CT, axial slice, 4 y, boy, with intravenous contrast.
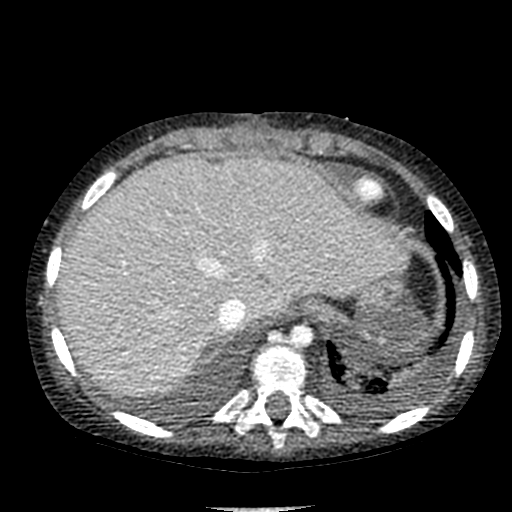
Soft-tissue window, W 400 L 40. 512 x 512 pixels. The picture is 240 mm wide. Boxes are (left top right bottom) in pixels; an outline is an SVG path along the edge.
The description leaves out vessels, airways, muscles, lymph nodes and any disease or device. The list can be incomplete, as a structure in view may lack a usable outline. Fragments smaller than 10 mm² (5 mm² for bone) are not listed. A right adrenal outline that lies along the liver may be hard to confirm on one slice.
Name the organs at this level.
Liver, spinal canal, esophagus, heart, spleen, stomach and left lung.
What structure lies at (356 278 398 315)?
Stomach.
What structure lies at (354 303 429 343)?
Spleen.
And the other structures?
Liver: outline M244 158L289 160L307 166L358 214L401 242L408 250L404 262L393 273L375 277L349 294H301L293 298L281 313L216 336L205 347L186 379L168 393L140 397L101 387L85 373L74 357L58 313L60 268L76 230L108 194L156 166L179 159L221 162Z; about 115.1 cm² on this slice
Spinal canal: (266 394 289 418)
Esophagus: (299 298 321 316)
Heart: (345 169 398 221); about 4.3 cm² on this slice
Left lung: (366 377 385 392); outline M424 210H429L451 236L462 264V274L457 285L455 318L443 340L439 337L444 329V286L434 256L424 241L418 225V218Z; about 5.8 cm² on this slice
Skeleton: (47 248 61 284); outline M54 329H57L63 336V339L71 357L73 373L64 365L56 352L52 339V332Z; outline M109 172L114 174V178L108 188L92 204L84 208L82 205L90 188L95 182Z; outline M117 412H122L146 420L155 426L169 432L170 434L168 436L158 437L132 429L121 422L115 416Z; outline M277 346L289 349L303 362L304 375L298 387L299 402L318 426L315 435H309L296 425L288 427L284 425L291 412L292 404L290 397L281 389H276L267 395L263 404L270 420L269 424L253 423L241 434L236 430L240 416L238 413L228 421L214 418L243 390L247 392V400L241 411L245 414L254 406L258 399V389L262 385L255 372L258 357Z; (271 432 285 447); (305 396 339 422); outline M417 408H425L426 412L420 419L414 423L396 431L382 430L384 426L400 414Z; (428 197 453 230); (456 332 473 373); (464 262 477 297)
Outer skin contour: outline M269 111L330 114L391 134L425 154L461 194L489 248L501 308L497 338L470 394L450 419L424 434L370 451L309 461L270 463L176 457L123 445L75 427L57 412L42 389L32 360L26 325V280L30 257L53 205L96 152L138 126L196 112Z